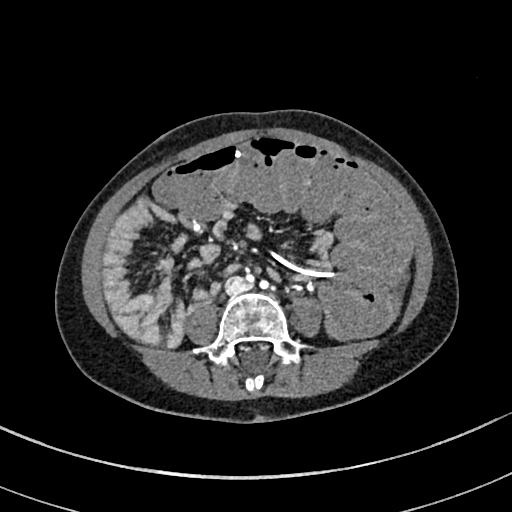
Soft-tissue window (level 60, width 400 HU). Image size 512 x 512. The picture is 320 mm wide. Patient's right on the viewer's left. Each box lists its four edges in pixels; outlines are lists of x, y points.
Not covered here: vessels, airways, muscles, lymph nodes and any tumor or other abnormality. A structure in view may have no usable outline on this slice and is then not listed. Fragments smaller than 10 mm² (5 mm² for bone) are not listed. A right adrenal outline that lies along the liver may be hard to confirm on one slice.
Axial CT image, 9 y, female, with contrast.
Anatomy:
Small intestine: outline (143, 193) (160, 209) (181, 216) (192, 224) (188, 229) (157, 219) (148, 223) (139, 231) (127, 257) (127, 282) (136, 296) (158, 287) (162, 282) (162, 262) (168, 256) (174, 260) (169, 273) (172, 301) (157, 316) (159, 332) (166, 334) (171, 329) (172, 314) (179, 301) (183, 300) (186, 309) (196, 287) (208, 290) (213, 282) (222, 284) (213, 301) (183, 319) (181, 342) (175, 349) (153, 347) (130, 337) (113, 320) (104, 300) (102, 260) (108, 233) (116, 218); left=171, top=233, right=189, bottom=253; outline (207, 244) (216, 244) (219, 246) (221, 250) (214, 262) (209, 266) (203, 264) (196, 268) (187, 269) (188, 263) (191, 259) (199, 258) (201, 256) (198, 248) (202, 245); left=195, top=223, right=208, bottom=235; outline (231, 205) (237, 206) (237, 209) (230, 218) (225, 228) (225, 240) (220, 241) (216, 238) (213, 228) (220, 221) (227, 208); left=222, top=264, right=242, bottom=278; left=240, top=241, right=246, bottom=247; left=246, top=222, right=261, bottom=240; left=265, top=267, right=281, bottom=283; left=292, top=274, right=311, bottom=281; left=306, top=229, right=333, bottom=271; 39.3 cm². Large intestine at outline (258, 137) (309, 144) (353, 160) (378, 182) (404, 213) (412, 231) (413, 250) (409, 261) (412, 274) (399, 315) (387, 330) (351, 341) (334, 340) (325, 331) (324, 310) (318, 295) (337, 274) (331, 260) (331, 251) (338, 243) (334, 233) (340, 216) (337, 211) (326, 221) (309, 223) (297, 213) (267, 213) (251, 203) (240, 202) (227, 205) (218, 219) (201, 221) (181, 215) (176, 208) (162, 207) (153, 199) (151, 188) (154, 180) (172, 166) (204, 152); 93.7 cm². Bones at outline (250, 293) (267, 296) (277, 303) (285, 318) (289, 338) (302, 346) (297, 350) (299, 357) (297, 362) (290, 360) (284, 363) (283, 357) (274, 351) (273, 343) (265, 339) (239, 341) (234, 345) (234, 353) (226, 359) (225, 364) (216, 363) (207, 351) (194, 352) (195, 349) (207, 347) (216, 340) (220, 323) (232, 296); left=246, top=375, right=263, bottom=390. Skin surface: outline (284, 109) (318, 112) (355, 128) (389, 153) (423, 190) (443, 225) (457, 273) (457, 315) (445, 341) (410, 373) (368, 397) (334, 409) (269, 423) (210, 421) (162, 413) (127, 401) (92, 381) (70, 356) (58, 329) (54, 308) (62, 255) (85, 209) (132, 158) (173, 128) (213, 114).